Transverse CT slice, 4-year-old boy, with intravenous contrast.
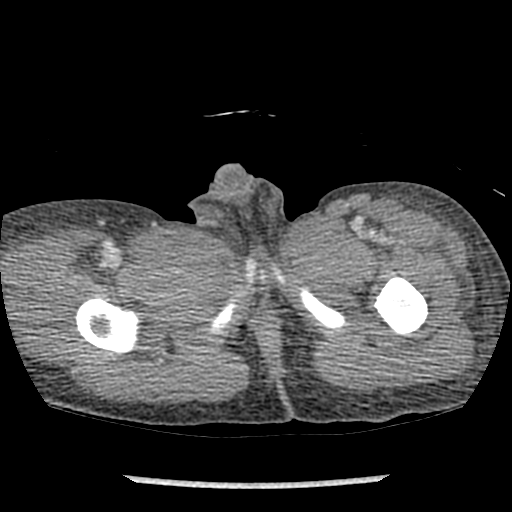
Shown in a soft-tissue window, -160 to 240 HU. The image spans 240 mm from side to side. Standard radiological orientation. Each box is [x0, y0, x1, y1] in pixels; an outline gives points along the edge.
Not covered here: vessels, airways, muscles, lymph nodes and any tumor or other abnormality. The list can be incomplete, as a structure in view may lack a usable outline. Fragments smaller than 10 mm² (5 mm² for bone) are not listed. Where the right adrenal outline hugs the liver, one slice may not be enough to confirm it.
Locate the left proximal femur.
Outline 396,275 403,275 409,278 424,294 429,303 430,312 426,322 412,335 403,335 391,331 374,309 374,300 379,290 390,277.
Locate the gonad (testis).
Outline 197,201 205,201 219,204 227,212 227,217 221,222 214,222 209,220 196,211 195,203.
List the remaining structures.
Right proximal femur: outline 98,298 110,301 125,310 132,309 137,312 137,334 135,343 130,351 126,353 106,351 88,342 76,330 74,320 79,305 84,300
Other bones: [213, 304, 234, 328]; outline 303,290 306,290 328,308 339,313 343,317 343,324 338,327 328,327 317,319 304,305 301,296
Skin surface: outline 226,166 241,167 272,184 294,212 307,210 337,188 378,181 422,184 459,203 479,224 510,273 510,302 489,359 466,399 442,413 409,415 375,423 189,427 106,421 70,413 52,405 32,379 1,303 1,218 25,206 66,199 117,200 143,206 170,218 180,218